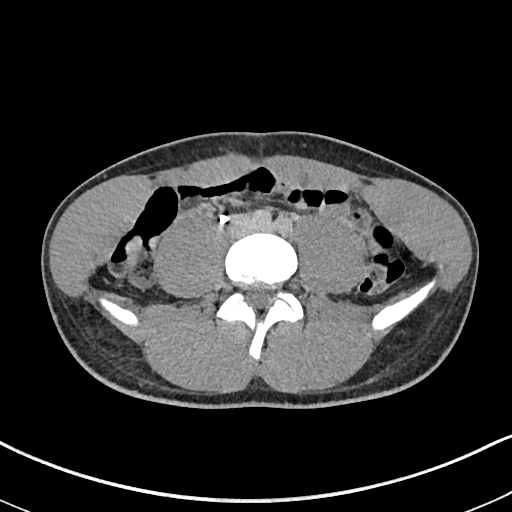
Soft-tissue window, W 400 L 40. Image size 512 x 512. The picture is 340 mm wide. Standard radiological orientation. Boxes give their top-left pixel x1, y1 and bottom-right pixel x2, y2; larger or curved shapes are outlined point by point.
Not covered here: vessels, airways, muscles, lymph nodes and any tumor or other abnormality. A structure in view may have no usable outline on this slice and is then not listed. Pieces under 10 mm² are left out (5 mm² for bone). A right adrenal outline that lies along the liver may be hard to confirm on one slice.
CT, axial slice, 15 y, boy, contrast given.
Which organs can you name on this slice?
Small intestine and large intestine.
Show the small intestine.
Outline [261, 165, 267, 166, 279, 179, 291, 185, 347, 187, 350, 191, 350, 205, 363, 209, 370, 215, 372, 222, 368, 236, 379, 250, 370, 254, 368, 241, 363, 234, 320, 217, 313, 208, 294, 207, 286, 203, 282, 195, 262, 195, 246, 191, 242, 194, 210, 199, 181, 201, 176, 189, 177, 184, 219, 184]; about 20.4 cm² on this slice.
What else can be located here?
Large intestine: outline [160, 185, 170, 185, 175, 190, 179, 200, 179, 212, 155, 244, 156, 280, 151, 287, 143, 289, 136, 287, 124, 277, 113, 276, 107, 268, 107, 261, 118, 239, 133, 225, 150, 193]; outline [375, 224, 381, 224, 393, 232, 396, 240, 394, 250, 403, 259, 405, 263, 405, 272, 399, 280, 381, 293, 366, 295, 356, 291, 356, 287, 366, 270, 370, 258, 375, 253, 383, 251, 370, 236, 370, 230]; about 26.4 cm² on this slice
Skeleton: outline [103, 299, 117, 305, 122, 309, 131, 312, 135, 316, 136, 322, 134, 324, 129, 324, 118, 319, 103, 305, 101, 301]; outline [236, 293, 240, 294, 243, 297, 242, 300, 253, 310, 255, 316, 255, 324, 252, 328, 242, 320, 233, 320, 229, 322, 218, 316, 217, 314, 222, 304, 230, 296]; outline [254, 233, 273, 234, 292, 247, 297, 259, 297, 267, 288, 278, 270, 284, 255, 279, 246, 283, 240, 280, 235, 281, 229, 277, 225, 267, 225, 259, 229, 249, 238, 240]; outline [279, 293, 290, 293, 299, 302, 302, 309, 302, 316, 294, 322, 291, 322, 289, 320, 278, 320, 274, 322, 266, 330, 260, 349, 260, 355, 258, 358, 255, 358, 250, 354, 249, 348, 255, 335, 257, 325, 259, 323, 264, 322, 267, 313, 274, 304, 274, 302, 277, 299, 282, 299, 281, 297, 278, 297]; outline [432, 282, 433, 283, 427, 291, 425, 297, 404, 316, 382, 329, 374, 328, 372, 324, 373, 320, 384, 308, 408, 298]
Outer skin contour: outline [286, 130, 336, 138, 384, 156, 434, 182, 465, 210, 477, 236, 479, 264, 467, 317, 447, 356, 421, 381, 391, 395, 313, 409, 181, 407, 126, 395, 93, 377, 73, 357, 60, 337, 42, 282, 40, 260, 44, 234, 60, 203, 98, 172, 161, 144, 212, 132]